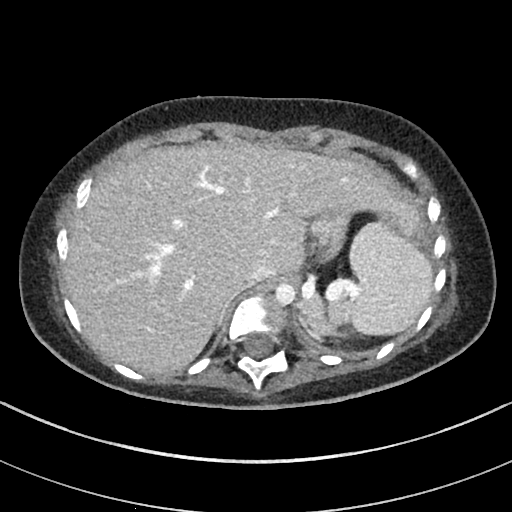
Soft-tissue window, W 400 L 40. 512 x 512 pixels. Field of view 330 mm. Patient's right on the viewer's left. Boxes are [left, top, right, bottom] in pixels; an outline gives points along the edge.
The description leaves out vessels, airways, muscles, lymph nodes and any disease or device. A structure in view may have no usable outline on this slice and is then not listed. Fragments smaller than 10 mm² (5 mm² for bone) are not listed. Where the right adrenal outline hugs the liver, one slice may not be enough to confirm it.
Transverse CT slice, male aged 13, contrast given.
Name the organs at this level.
Spinal canal, liver, spleen, stomach, pancreas, right adrenal gland and left adrenal gland.
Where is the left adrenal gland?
Outline 300,319 313,331 333,331 343,333 346,335 320,335 319,336 324,339 324,341 318,340 313,337 302,326 299,320; 1.1 cm².
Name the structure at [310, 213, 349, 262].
Stomach.
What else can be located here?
Spinal canal: [244, 333, 273, 356]
Liver: outline 224,146 289,149 349,160 386,185 407,207 409,215 403,217 375,208 336,209 310,215 305,219 301,265 294,269 271,266 254,269 249,279 224,301 199,352 178,369 148,370 108,355 88,335 67,287 68,247 80,212 108,175 140,156 161,150; 181.2 cm²
Spleen: outline 369,223 381,224 413,245 431,268 431,289 422,309 409,325 391,334 363,333 355,327 351,316 353,304 362,295 363,287 352,268 350,250 357,233; 28.9 cm²
Pancreas: [301, 292, 351, 330]; 5.7 cm²
Right adrenal gland: outline 245,285 247,285 248,287 240,291 229,301 226,306 222,322 220,326 217,327 217,322 225,302 236,291
Bones: [58, 230, 67, 258]; [65, 300, 79, 330]; [77, 180, 90, 207]; [115, 364, 141, 378]; [189, 358, 209, 373]; [230, 297, 268, 339]; outline 280,351 283,352 285,362 287,365 286,368 280,371 271,371 266,374 261,379 258,388 256,387 251,376 238,365 241,359 245,356 256,362 260,362 274,356; [321, 355, 340, 364]; [377, 343, 393, 358]; [405, 165, 415, 175]; [418, 308, 431, 328]; [428, 199, 439, 220]; [434, 237, 445, 256]; [435, 270, 445, 289]
Skin surface: outline 192,96 343,100 387,110 423,129 462,175 479,205 489,233 495,264 495,298 490,318 481,334 454,358 402,385 337,403 274,410 221,409 141,399 101,385 62,362 33,333 20,298 20,244 32,207 56,171 104,130 147,106